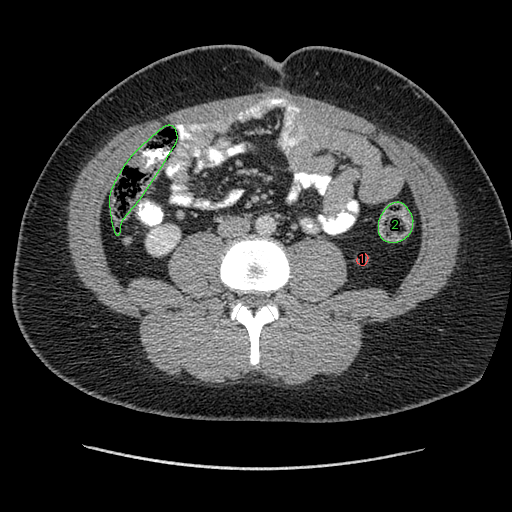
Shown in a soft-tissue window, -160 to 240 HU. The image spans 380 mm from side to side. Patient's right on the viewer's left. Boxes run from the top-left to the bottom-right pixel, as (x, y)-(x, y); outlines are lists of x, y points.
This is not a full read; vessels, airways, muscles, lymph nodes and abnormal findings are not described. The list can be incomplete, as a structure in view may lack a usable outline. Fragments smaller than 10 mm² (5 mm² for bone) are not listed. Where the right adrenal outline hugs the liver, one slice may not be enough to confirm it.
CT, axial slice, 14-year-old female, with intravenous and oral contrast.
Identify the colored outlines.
1: left kidney
2: large intestine
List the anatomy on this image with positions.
Large intestine: outline (168, 124) (175, 128) (176, 142) (140, 199) (122, 220) (120, 232) (116, 235) (112, 226) (109, 207) (109, 195) (114, 181) (130, 156) (160, 128); (378, 201)-(413, 242)
Small intestine: (136, 198)-(161, 225); outline (271, 97) (286, 100) (328, 126) (367, 138) (376, 147) (383, 163) (400, 170) (403, 182) (397, 194) (380, 203) (361, 201) (357, 218) (343, 232) (305, 232) (299, 219) (306, 214) (318, 213) (323, 207) (322, 197) (314, 188) (308, 187) (294, 205) (288, 203) (291, 171) (274, 141) (274, 122) (240, 135) (237, 138) (240, 150) (198, 171) (189, 180) (190, 189) (207, 199) (219, 198) (232, 188) (244, 188) (237, 202) (220, 208) (173, 204) (170, 181) (164, 168) (179, 139) (176, 124) (226, 118)
Right kidney: (145, 223)-(180, 255)
Left kidney: (356, 253)-(368, 265)
Bones: outline (256, 239) (271, 242) (283, 252) (288, 261) (288, 275) (290, 277) (287, 278) (284, 284) (274, 290) (243, 290) (230, 287) (220, 277) (223, 257) (235, 244) (242, 241) (255, 241); outline (239, 303) (244, 306) (253, 317) (264, 306) (273, 306) (277, 310) (277, 318) (274, 318) (271, 321) (265, 323) (260, 330) (258, 346) (259, 360) (255, 364) (251, 363) (250, 361) (250, 341) (247, 328) (241, 322) (239, 322) (235, 318) (232, 319) (231, 317) (234, 307)
Skin surface: outline (216, 44) (245, 46) (278, 59) (310, 46) (327, 46) (361, 54) (392, 68) (416, 84) (455, 123) (495, 189) (510, 224) (511, 239) (509, 297) (491, 354) (481, 375) (469, 387) (423, 407) (354, 421) (307, 423) (187, 419) (139, 411) (89, 395) (57, 376) (31, 349) (14, 315) (12, 279) (24, 210) (52, 153) (77, 120) (102, 95) (133, 73) (177, 52)